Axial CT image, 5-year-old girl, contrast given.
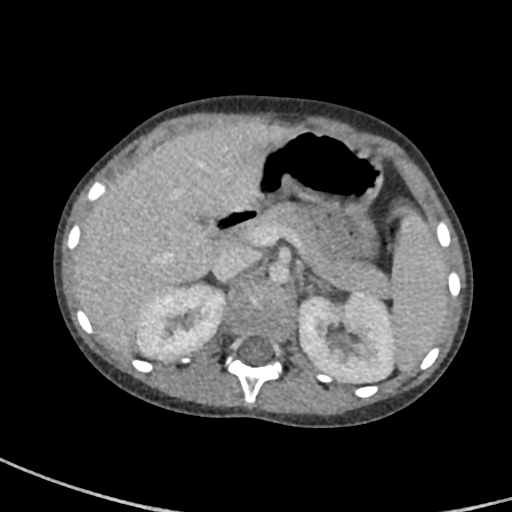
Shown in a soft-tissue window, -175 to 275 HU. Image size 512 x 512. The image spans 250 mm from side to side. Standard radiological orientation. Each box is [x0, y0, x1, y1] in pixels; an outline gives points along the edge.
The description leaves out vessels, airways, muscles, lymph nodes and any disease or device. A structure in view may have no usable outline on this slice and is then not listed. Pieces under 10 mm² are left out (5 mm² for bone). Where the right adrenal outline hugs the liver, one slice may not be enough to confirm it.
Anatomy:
The spinal canal is at [241, 333, 270, 363]. Liver: outline 241,123 300,129 261,157 253,203 196,216 206,233 221,245 210,268 195,279 163,287 149,296 135,321 133,354 120,353 98,332 76,288 74,265 84,220 122,175 162,144 191,132. Spleen at outline 401,200 411,203 429,228 443,261 446,280 446,305 441,329 428,351 404,370 400,370 396,363 392,317 392,270 401,226 396,203. Stomach at outline 302,130 336,136 378,161 382,182 368,208 375,228 373,232 364,233 348,215 294,193 265,204 258,200 256,193 264,156. Pancreas: outline 284,202 296,204 306,214 313,229 317,249 325,258 362,261 374,265 388,278 391,295 385,298 365,291 344,289 325,280 305,262 296,234 284,225 271,223 261,225 247,233 243,230 268,208. Duodenum: [214, 208, 258, 232]. The small intestine is at outline 301,201 318,204 340,212 351,219 365,235 376,233 381,244 378,255 370,259 338,259 325,256 318,246 312,220 299,203. Left adrenal gland: [308, 275, 332, 292]. Right kidney: outline 197,284 213,286 224,296 221,319 212,336 198,348 176,358 153,358 142,354 137,346 136,332 138,318 145,304 166,288. Left kidney: outline 355,292 379,299 387,308 391,321 393,366 386,376 376,381 352,383 336,379 317,367 300,345 299,309 304,301 321,297 340,305. The bones are at [67, 226, 79, 248]; [77, 311, 92, 332]; [88, 182, 104, 200]; [132, 360, 151, 372]; outline 229,358 231,358 232,362 235,360 239,360 246,366 252,368 273,365 276,362 278,362 281,367 281,370 278,372 278,376 276,378 265,380 255,395 254,400 252,402 248,402 245,399 245,393 239,378 228,369 229,364 227,363 227,360; [356, 386, 377, 397]; [421, 348, 438, 368]; [437, 223, 449, 246]; [448, 273, 460, 295]. Skin surface: outline 229,94 312,98 371,114 400,131 418,148 443,188 469,248 473,277 471,310 461,344 447,368 421,396 400,410 374,421 343,427 297,427 245,417 203,417 179,413 148,403 115,385 86,358 68,330 56,297 53,254 62,211 77,183 103,154 154,114 192,100.